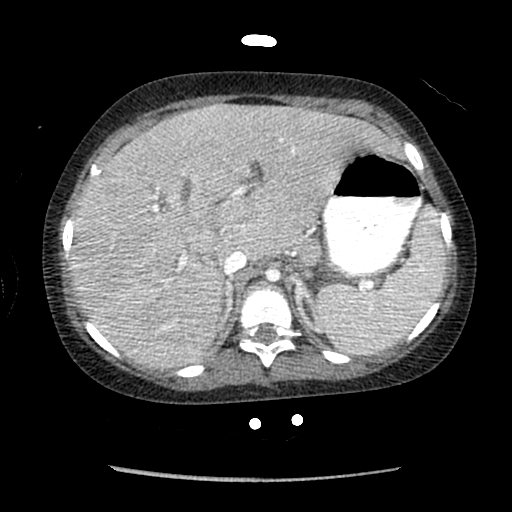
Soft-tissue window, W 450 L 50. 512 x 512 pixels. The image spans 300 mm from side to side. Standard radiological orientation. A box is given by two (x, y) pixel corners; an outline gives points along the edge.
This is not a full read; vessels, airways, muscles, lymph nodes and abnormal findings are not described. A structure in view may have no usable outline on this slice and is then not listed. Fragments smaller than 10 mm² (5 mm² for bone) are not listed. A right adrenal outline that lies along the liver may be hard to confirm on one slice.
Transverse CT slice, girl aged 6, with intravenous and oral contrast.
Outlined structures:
- Vertebral canal: (257, 323)-(276, 342)
- Liver: outline (222, 104) (289, 106) (357, 118) (389, 136) (405, 159) (366, 147) (348, 154) (338, 166) (317, 218) (298, 250) (293, 254) (255, 259) (222, 282) (216, 330) (203, 354) (180, 365) (147, 363) (113, 343) (90, 319) (80, 302) (73, 263) (80, 214) (100, 172) (128, 142) (170, 118)
- Spleen: outline (426, 203) (432, 204) (439, 212) (448, 264) (445, 284) (417, 323) (392, 345) (364, 353) (339, 352) (328, 341) (318, 320) (315, 302) (320, 290) (338, 283) (362, 290) (379, 287) (410, 255) (414, 230)
- Stomach: outline (367, 152) (407, 165) (421, 183) (423, 198) (409, 235) (391, 267) (377, 275) (351, 277) (336, 270) (328, 259) (323, 211) (343, 166) (353, 157)
- Right adrenal: (219, 284)-(233, 333)
- Left adrenal: outline (294, 272) (303, 282) (311, 300) (315, 320) (312, 316) (310, 306) (304, 298) (302, 300) (302, 306) (305, 316) (313, 326) (315, 331) (311, 330) (304, 323) (298, 312) (295, 300) (296, 284) (290, 278) (291, 274)
- Bone: (62, 220)-(74, 247); outline (88, 323) (92, 323) (96, 326) (96, 328) (117, 351) (117, 355) (111, 353) (102, 347) (91, 336) (86, 328) (86, 325); (91, 165)-(100, 175); (178, 365)-(202, 377); outline (244, 340) (258, 342) (264, 345) (269, 345) (278, 340) (289, 340) (292, 343) (293, 347) (278, 351) (275, 354) (272, 362) (266, 366) (255, 352) (246, 351) (240, 346) (240, 343); (241, 290)-(291, 327); (324, 350)-(348, 363); (405, 144)-(423, 169); outline (433, 304) (438, 305) (434, 316) (419, 333) (409, 339) (408, 337) (413, 331) (413, 329); (441, 214)-(451, 245)
- Body surface (skin): outline (229, 70) (330, 74) (370, 82) (403, 102) (428, 132) (450, 168) (471, 215) (476, 272) (463, 329) (450, 352) (427, 373) (399, 385) (369, 391) (251, 403) (177, 405) (146, 401) (113, 391) (87, 375) (68, 354) (50, 313) (42, 272) (44, 220) (65, 165) (98, 118) (131, 90) (167, 76)